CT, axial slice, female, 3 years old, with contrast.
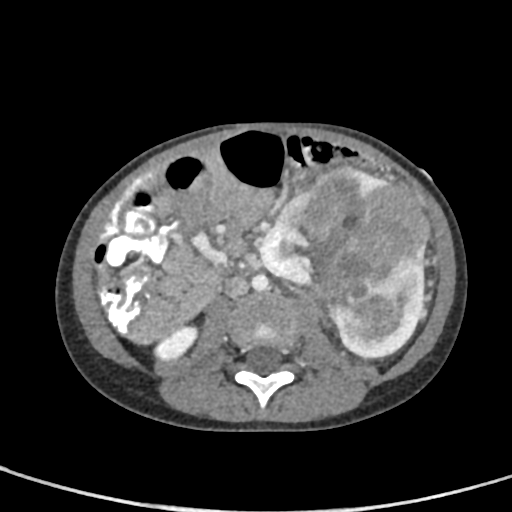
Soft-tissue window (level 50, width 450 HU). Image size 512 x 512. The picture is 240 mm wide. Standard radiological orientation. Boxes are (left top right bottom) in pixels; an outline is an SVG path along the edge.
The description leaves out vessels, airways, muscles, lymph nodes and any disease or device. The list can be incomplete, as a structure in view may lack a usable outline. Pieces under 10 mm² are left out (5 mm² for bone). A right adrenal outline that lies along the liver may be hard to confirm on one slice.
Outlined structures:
The large intestine is at outline M104 239L107 246L106 260L114 269L119 270L130 264L144 263L162 272L151 297L125 335L116 333L107 321L94 288L93 252L96 244Z; outline M247 129L282 130L313 136L361 150L381 165L377 169H369L343 164L318 172L286 166L281 187H254L239 181L229 172L219 150L222 140Z; 20.7 cm². Small intestine at outline M213 143H217L222 165L235 180L249 188L275 190V202L243 232L242 237L249 248L238 258L223 249L228 230L223 219L215 224L213 235L205 229L191 236L178 230L168 233L174 243L191 246L210 265L224 270L226 276L215 287L216 295L192 319L153 343H138L127 336L156 293L164 271L151 264L149 256L144 253L121 267L110 264L108 240L98 234L114 201L130 183L169 158Z; 37.6 cm². Right kidney at outline M191 324H194L197 328V338L189 350L180 358L172 361H160L154 356L153 349L162 339L174 331Z; 2.4 cm². Left kidney at outline M341 166L355 168L406 188L420 203L430 224L424 250L419 320L401 348L378 359L362 357L347 349L325 309L296 285L273 275L260 255L262 241L289 199L309 189L318 176Z; 48.4 cm². Bones at outline M241 371H248L262 378H265L273 373L288 371L291 372L294 377L290 382L278 387L269 396L264 406L262 407L258 397L252 389L249 386L238 382L235 379V375Z. Skin surface: outline M253 123L329 124L372 136L426 172L455 217L467 264V295L457 336L433 378L412 397L382 413L347 425L313 431L189 429L145 417L115 403L84 378L68 354L56 315V274L70 229L90 197L125 164L163 142L212 126Z.